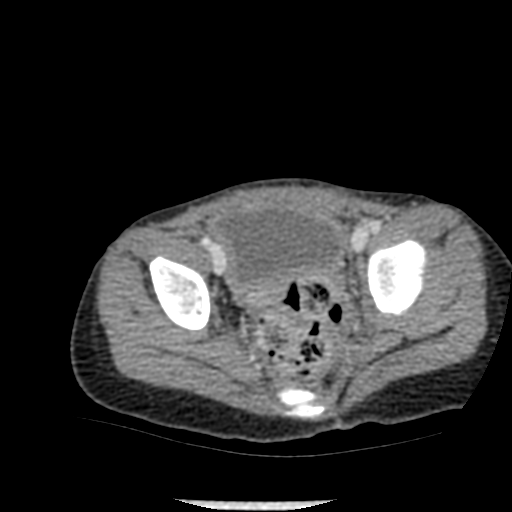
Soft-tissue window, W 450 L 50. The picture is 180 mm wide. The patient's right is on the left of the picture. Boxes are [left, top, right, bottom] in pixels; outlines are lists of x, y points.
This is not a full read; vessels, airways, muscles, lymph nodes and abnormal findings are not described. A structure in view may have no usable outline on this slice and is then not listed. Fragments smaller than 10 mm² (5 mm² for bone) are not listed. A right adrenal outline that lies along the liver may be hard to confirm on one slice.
Transverse CT slice, girl, younger than 2 years, IV and oral contrast given.
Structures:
The large intestine is at outline 296,275 312,275 325,280 342,295 349,309 349,327 342,342 324,363 305,373 284,371 270,365 261,356 255,336 256,316 268,295 284,280. Urinary bladder: outline 242,207 294,207 328,220 339,232 335,259 320,269 279,271 248,280 237,278 230,270 227,247 216,236 212,219 222,212. Bones: outline 159,258 189,268 202,279 208,292 210,304 208,319 203,327 193,330 185,328 170,319 161,306 150,272 152,263; [280, 389, 323, 416]; outline 406,240 415,242 423,251 423,264 419,267 421,271 417,274 420,278 420,290 412,303 399,314 382,312 377,307 369,289 367,274 369,260 379,250. Skin surface: outline 286,177 413,193 438,200 468,215 510,254 507,299 510,308 485,366 467,396 445,411 420,419 363,425 283,443 236,441 162,427 114,412 93,400 74,373 70,341 82,293 94,266 108,246 131,224 157,210 229,186.